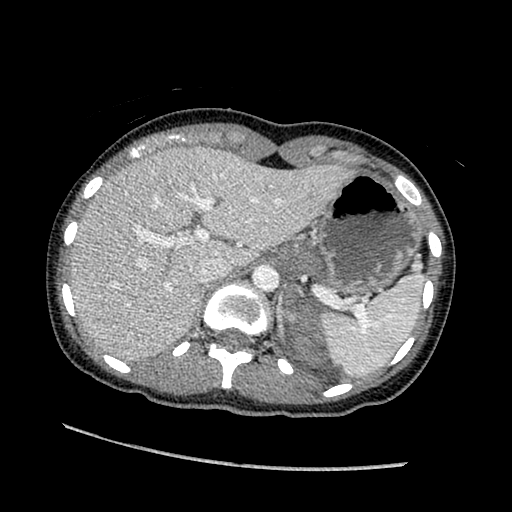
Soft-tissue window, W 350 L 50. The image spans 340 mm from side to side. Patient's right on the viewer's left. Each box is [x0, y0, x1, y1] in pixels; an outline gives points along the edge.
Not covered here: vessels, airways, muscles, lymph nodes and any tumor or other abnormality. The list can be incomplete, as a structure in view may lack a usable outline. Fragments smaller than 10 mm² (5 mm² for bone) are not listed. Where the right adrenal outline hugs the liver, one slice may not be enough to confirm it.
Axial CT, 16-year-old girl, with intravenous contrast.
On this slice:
[{"structure": "vertebral canal", "location": ["outline 225,328 237,328 244,333 246,343 242,349 229,350 220,345 218,341 218,333"]},
{"structure": "liver", "location": ["outline 179,147 214,148 266,168 295,170 336,164 356,173 335,191 320,213 295,234 244,266 202,286 197,294 193,317 175,342 143,359 122,359 94,346 82,327 70,277 75,237 90,202 108,179 146,156"], "area": "area 152.0 cm²"},
{"structure": "spleen", "location": ["outline 418,253 422,259 423,285 417,317 411,330 386,362 359,378 349,379 332,363 320,313 340,313 357,319 376,296 412,273 412,262"], "area": "area 27.4 cm²"},
{"structure": "stomach", "location": ["outline 366,174 381,180 414,212 421,227 421,238 409,261 386,285 370,291 347,292 340,289 328,273 318,242 318,231 337,192 353,178"], "area": "area 39.3 cm²"},
{"structure": "left adrenal", "location": ["outline 281,291 283,292 282,306 296,318 295,322 289,322 282,315 281,316 285,335 284,343 282,342 278,332 276,316 277,301 279,293"], "area": "area 1.9 cm²"},
{"structure": "bone", "location": ["outline 64,284 66,284 69,287 72,295 74,308 73,315 71,315 68,312 63,301 62,288", "[64, 222, 77, 244]", "outline 97,177 101,178 102,180 100,186 89,197 85,197 84,190 86,186 90,181", "outline 105,355 111,356 123,362 129,368 129,371 121,372 113,368 105,361", "[131, 149, 139, 156]", "[172, 341, 189, 356]", "outline 226,286 250,290 254,296 252,298 247,298 241,293 228,295 223,299 225,300 221,302 221,305 217,310 224,314 229,312 234,317 237,317 251,325 260,316 260,310 263,309 266,317 266,325 264,329 257,333 249,334 236,327 216,329 206,323 204,320 204,312 208,302 218,290", "outline 212,344 214,344 217,348 222,348 230,353 244,351 251,355 251,359 248,362 243,362 235,367 231,375 231,385 228,388 222,386 223,370 221,363 217,359 209,355 210,346", "[277, 359, 293, 374]", "outline 343,383 351,385 351,387 346,392 335,396 324,395 324,392 331,387", "outline 411,337 413,338 413,342 406,354 395,363 392,363 391,361 398,350", "outline 399,176 402,176 409,181 418,191 421,199 419,204 416,205 409,201 398,189 395,183", "outline 427,281 430,281 433,286 433,295 429,305 427,307 424,307 422,300 423,288", "outline 431,232 436,235 440,241 441,252 438,256 435,256 431,252 429,246 428,236"]},
{"structure": "body surface (skin)", "location": ["outline 189,108 229,108 280,124 318,121 356,128 395,148 424,177 451,231 455,278 439,340 419,375 396,397 340,417 245,417 215,409 175,409 103,385 80,371 65,355 54,334 46,299 48,241 62,202 83,173 126,131 151,118"]}]